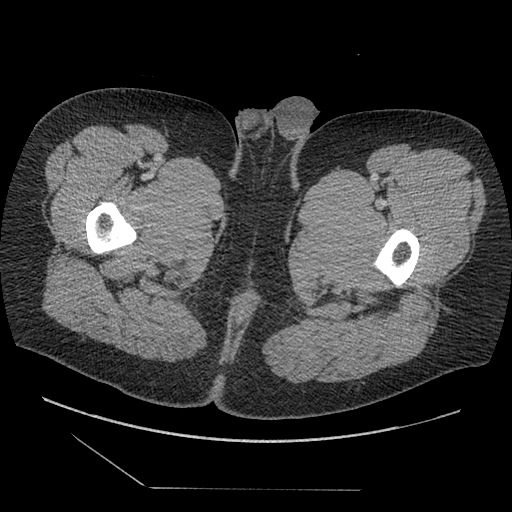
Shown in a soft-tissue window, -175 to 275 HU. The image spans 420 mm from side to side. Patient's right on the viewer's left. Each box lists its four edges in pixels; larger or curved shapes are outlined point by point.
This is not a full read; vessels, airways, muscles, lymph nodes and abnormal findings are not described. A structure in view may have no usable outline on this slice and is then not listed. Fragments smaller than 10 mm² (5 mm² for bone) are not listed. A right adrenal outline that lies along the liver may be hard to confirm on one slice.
Axial CT, 15-year-old male, with intravenous and oral contrast.
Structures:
Gonads (testes): left=241, top=110, right=261, bottom=129; left=277, top=96, right=314, bottom=134; 10.0 cm²
Bones: left=85, top=202, right=136, bottom=253; left=375, top=229, right=420, bottom=285
Skin surface: outline (104, 88) (144, 88) (186, 96) (212, 106) (228, 118) (243, 110) (269, 108) (286, 98) (302, 95) (315, 107) (320, 122) (355, 112) (413, 108) (450, 114) (471, 124) (489, 153) (510, 221) (510, 289) (499, 332) (487, 360) (356, 409) (317, 417) (262, 421) (230, 415) (211, 405) (168, 407) (149, 403) (22, 347) (12, 332) (1, 290) (1, 220) (12, 179) (32, 132) (48, 111) (69, 98)